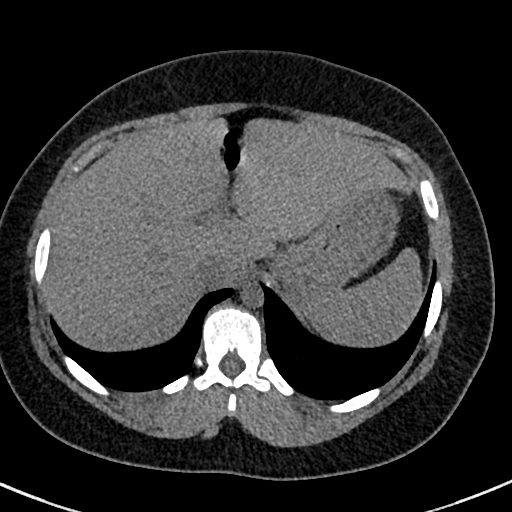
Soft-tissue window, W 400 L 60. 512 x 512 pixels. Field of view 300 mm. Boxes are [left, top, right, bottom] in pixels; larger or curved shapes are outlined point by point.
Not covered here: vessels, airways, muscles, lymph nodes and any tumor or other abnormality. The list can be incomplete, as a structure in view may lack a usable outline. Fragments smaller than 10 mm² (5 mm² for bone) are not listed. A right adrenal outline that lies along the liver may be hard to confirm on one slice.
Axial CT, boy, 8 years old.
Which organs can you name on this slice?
Liver, right lung, spinal canal, large intestine, left lung, stomach and spleen.
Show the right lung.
Outline 225,288 232,293 214,303 203,316 199,346 189,368 176,379 154,389 126,391 101,383 66,354 53,328 55,325 68,340 92,352 116,354 147,350 175,338 186,325 196,305 207,294.
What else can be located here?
- Liver: outline 204,118 220,118 227,123 219,155 224,172 231,178 238,171 246,125 255,119 273,119 317,126 361,140 387,156 410,186 406,190 387,185 375,186 344,198 311,230 279,240 258,261 256,275 251,281 204,290 176,330 161,341 116,351 92,349 78,343 64,332 55,318 45,285 53,221 60,201 79,176 125,138 156,126
- Spinal canal: [219, 353, 245, 378]
- Large intestine: [222, 128, 241, 175]
- Left lung: outline 267,288 308,334 322,342 356,350 373,350 397,342 416,319 430,289 430,297 427,316 413,350 384,383 351,397 319,399 293,387 282,376 268,350 264,318 264,291
- Stomach: outline 374,189 385,190 397,203 397,228 385,253 365,271 336,288 292,297 271,274 270,262 289,246 320,229 329,213 342,202
- Spleen: outline 406,246 412,247 419,256 422,295 417,311 395,339 380,346 358,347 331,341 318,333 300,307 304,297 313,293 344,291 383,270
- Skeleton: [35, 230, 49, 281]; outline 66,358 71,359 87,372 103,387 106,393 102,394 94,391 77,379 69,370 65,360; [163, 376, 187, 393]; outline 231,308 249,314 259,326 260,352 256,376 259,379 267,379 258,372 267,359 271,360 277,372 291,388 290,394 283,394 271,382 265,391 248,383 236,387 225,386 217,381 204,389 198,389 194,385 194,381 208,368 204,348 206,321 215,312 with a hole 234,347 237,348 246,367 232,382 218,369 218,363 227,349 232,350; [196, 358, 201, 365]; [228, 394, 235, 410]; outline 376,389 378,390 378,394 369,403 357,409 345,412 333,411 331,409 332,406 342,404 356,396; [421, 181, 438, 218]; outline 437,282 441,287 441,305 437,319 430,332 426,335 425,328 428,318 428,312 430,308 432,293
- Outer skin contour: outline 235,49 307,54 363,72 400,89 439,126 479,204 489,239 495,284 495,311 487,351 463,398 442,427 417,449 379,467 316,479 276,481 227,473 163,471 116,463 75,449 44,430 23,408 1,375 0,215 1,207 26,168 74,114 120,80 176,58